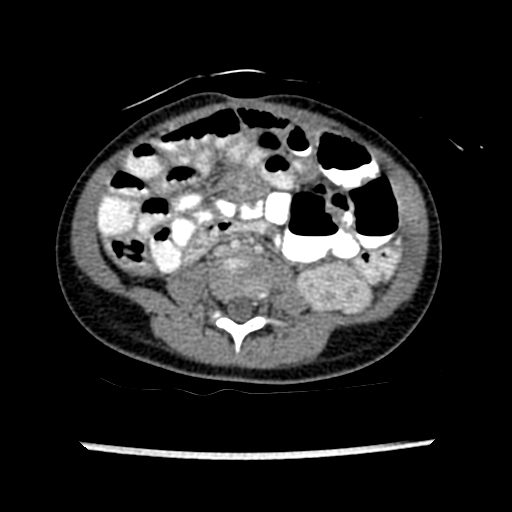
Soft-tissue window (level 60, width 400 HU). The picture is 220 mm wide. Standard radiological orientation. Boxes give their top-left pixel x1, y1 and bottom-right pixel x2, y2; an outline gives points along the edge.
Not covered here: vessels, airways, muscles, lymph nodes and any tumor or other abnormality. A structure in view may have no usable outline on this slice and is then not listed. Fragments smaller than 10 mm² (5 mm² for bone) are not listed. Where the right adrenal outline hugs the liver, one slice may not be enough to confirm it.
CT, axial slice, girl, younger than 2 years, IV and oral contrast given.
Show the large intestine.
At x1=105 y1=236 x2=150 y2=271; outline [227, 220, 240, 220, 244, 222, 265, 220, 273, 224, 278, 229, 278, 233, 275, 237, 255, 233, 233, 234, 214, 243, 203, 251, 193, 262, 185, 263, 183, 261, 182, 254, 184, 248, 189, 243, 196, 228, 204, 222]; x1=350 y1=248 x2=402 y2=282.
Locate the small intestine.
Outline [227, 108, 267, 110, 309, 125, 335, 130, 363, 145, 379, 163, 397, 199, 399, 239, 345, 259, 298, 266, 275, 252, 268, 241, 269, 226, 263, 219, 211, 221, 203, 223, 189, 237, 178, 267, 163, 273, 154, 267, 141, 236, 108, 235, 99, 229, 98, 208, 104, 188, 115, 169, 137, 145, 166, 130].
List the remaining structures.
Left kidney: outline [325, 264, 341, 264, 368, 285, 371, 298, 365, 308, 351, 312, 317, 311, 309, 305, 298, 291, 298, 277, 305, 270]
Skeleton: outline [221, 317, 225, 317, 238, 325, 244, 324, 255, 317, 261, 317, 264, 319, 265, 322, 261, 327, 248, 332, 242, 338, 239, 349, 237, 351, 233, 336, 224, 328, 219, 327, 216, 324, 216, 321]
Outer skin contour: outline [198, 92, 211, 92, 243, 102, 276, 94, 299, 94, 320, 100, 376, 130, 419, 171, 439, 218, 441, 267, 427, 310, 415, 328, 390, 353, 352, 373, 313, 383, 228, 383, 181, 375, 115, 351, 89, 333, 74, 316, 62, 292, 56, 269, 56, 234, 72, 187, 92, 159, 137, 118, 167, 102]